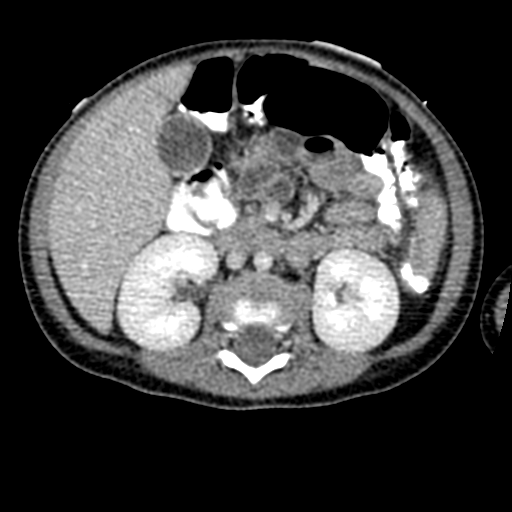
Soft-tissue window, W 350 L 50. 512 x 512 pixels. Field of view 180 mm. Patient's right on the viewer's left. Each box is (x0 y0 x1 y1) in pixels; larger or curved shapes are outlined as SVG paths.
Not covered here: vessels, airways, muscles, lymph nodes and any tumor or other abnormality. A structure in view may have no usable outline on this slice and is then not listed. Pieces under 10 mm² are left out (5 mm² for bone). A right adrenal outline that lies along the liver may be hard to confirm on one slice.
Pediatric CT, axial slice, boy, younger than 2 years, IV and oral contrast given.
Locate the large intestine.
Outline M212 156L223 158L229 167L234 197L240 212L239 218L226 229L210 237L183 229L165 230L172 177L198 172Z; outline M257 51L303 54L348 72L381 89L410 118L415 128L414 156L426 176L414 232L416 270L430 282L423 296L406 291L396 273L401 249L392 243L374 208V201L384 183L375 173L362 167L361 159L354 152L327 135L305 136L282 127L247 125L237 110L227 131L219 134L186 111L175 109L176 100L197 59L212 54L237 55Z.
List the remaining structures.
- Liver: outline M185 63L190 64V72L153 135L155 158L169 176L163 223L127 263L114 296L111 328L102 333L75 310L52 262L47 226L56 179L72 140L102 106L151 75Z
- Right kidney: outline M173 231L197 234L210 241L217 252L218 266L210 280L189 273L173 278L175 293L171 299L174 302L187 300L198 306L199 326L185 345L155 351L126 337L116 321V303L125 271L135 255L153 239Z
- Gallbladder: outline M175 112H183L198 120L208 131L212 142L209 156L202 167L178 174H172L162 166L155 150L156 132L160 123L165 117Z
- Duodenum: (214 217 283 253)
- Small intestine: outline M273 129H283L302 137L325 136L354 154L360 168L381 181L383 186L372 199V210L388 238L384 253L353 246L326 247L313 255L309 265L303 269L292 267L276 253L289 236L300 230L322 232L328 229L332 224L322 215L325 208L352 194L317 185L293 161L283 167L295 183V194L289 205L279 207L273 199L265 204L240 200L235 192L236 177L228 154Z
- Spinal canal: (233 324 276 367)
- Left kidney: outline M337 248H355L376 256L389 267L397 284V321L380 344L365 352L341 351L328 346L319 338L312 324L316 270L321 259Z
- Spleen: (416 171 447 279)
- Bones: outline M223 350H227L233 353L243 363L253 368H258L264 365L274 356L280 354H288L289 357L284 365L272 369L253 383L241 371L234 367L226 365L222 361L218 354Z; (235 301 275 322)
- Skin surface: outline M225 41L311 42L371 62L420 99L461 150L473 176L482 211L485 281L458 338L415 377L379 393L323 406L255 410L214 408L145 393L85 371L55 349L36 321L22 280L17 231L28 180L50 139L79 102L133 66L171 50Z